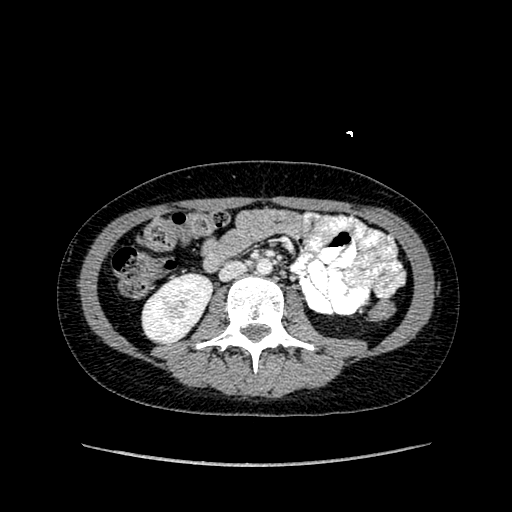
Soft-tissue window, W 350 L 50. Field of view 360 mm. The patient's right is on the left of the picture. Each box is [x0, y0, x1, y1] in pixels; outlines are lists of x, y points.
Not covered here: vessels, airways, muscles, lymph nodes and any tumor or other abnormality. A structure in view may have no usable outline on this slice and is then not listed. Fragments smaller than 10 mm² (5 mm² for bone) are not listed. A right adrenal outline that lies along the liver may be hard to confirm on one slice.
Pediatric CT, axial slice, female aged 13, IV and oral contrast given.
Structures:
[{"structure": "small intestine", "location": ["outline 252,209 353,216 392,236 397,258 405,270 405,282 391,297 374,295 367,304 350,314 315,311 306,302 300,284 289,276 289,265 299,254 299,245 286,233 257,241 216,271 205,271 201,255 204,241 220,238 235,227 235,217 240,212"]},
{"structure": "large intestine", "location": ["outline 215,209 224,210 230,215 226,225 203,237 178,243 166,253 166,256 176,258 176,267 159,278 143,298 132,299 120,294 111,267 111,257 117,248 124,245 138,246 135,236 154,218 168,217 177,211", "[368, 300, 396, 322]"]},
{"structure": "right kidney", "location": ["outline 187,273 201,274 209,279 212,285 209,299 197,321 181,338 169,343 156,343 145,334 142,326 144,306 160,287"]},
{"structure": "bones", "location": ["outline 250,276 273,282 279,288 284,306 280,319 282,328 291,337 311,344 312,350 301,346 285,346 281,343 275,347 265,347 260,351 258,367 254,371 251,354 241,346 229,344 223,349 220,345 196,347 197,344 209,341 225,331 230,324 227,312 228,293 236,282 with a hole 248,323 266,324 271,328 271,332 254,343 239,331 241,326"]},
{"structure": "skin surface", "location": ["outline 238,160 313,162 353,170 400,193 432,220 443,236 455,265 459,312 455,334 444,361 417,392 393,405 358,413 316,417 204,415 131,401 100,385 81,367 62,332 56,304 62,259 79,228 105,204 147,180 189,166"]}]